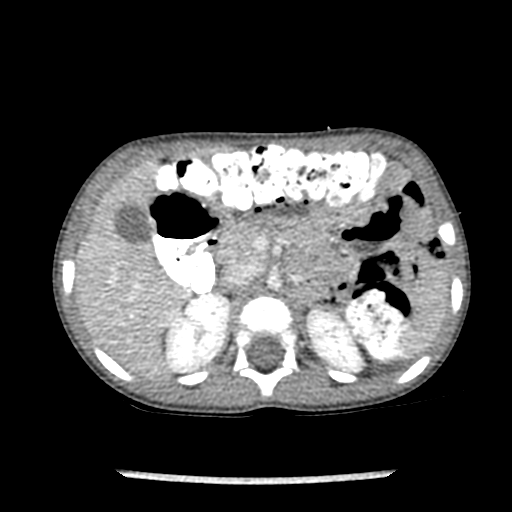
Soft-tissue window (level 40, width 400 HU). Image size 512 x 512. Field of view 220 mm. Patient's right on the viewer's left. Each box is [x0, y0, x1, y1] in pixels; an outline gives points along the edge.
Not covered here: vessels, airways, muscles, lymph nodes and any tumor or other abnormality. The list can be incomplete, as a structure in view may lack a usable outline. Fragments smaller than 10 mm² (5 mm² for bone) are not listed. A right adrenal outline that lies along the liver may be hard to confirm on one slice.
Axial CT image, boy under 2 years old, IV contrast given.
Outlined structures:
Liver: outline 146,160 154,160 157,167 151,176 151,189 143,195 145,209 131,202 122,204 113,212 113,227 131,245 151,244 164,274 172,282 193,292 165,329 164,362 171,377 160,381 142,378 103,351 88,333 73,295 76,255 100,200 115,181; [174, 147, 240, 159]; 25.7 cm²
Gallbladder: outline 127,204 138,207 147,215 151,225 153,236 150,241 140,244 132,243 124,238 116,229 114,225 115,215 121,207; 2.2 cm²
Large intestine: outline 261,143 299,149 304,153 378,150 409,170 395,190 419,211 428,209 435,225 433,233 412,241 430,259 443,266 419,282 414,298 412,329 397,342 400,349 416,355 416,358 390,364 375,361 355,339 346,321 345,305 356,261 328,237 328,232 336,224 354,219 357,212 352,206 334,211 308,195 281,202 255,203 239,214 219,238 212,255 218,271 212,290 197,294 191,287 168,277 152,244 155,231 146,200 153,189 153,177 158,168 163,163 181,158 200,158 209,162 213,154 234,153; 54.9 cm²
Right kidney: outline 206,293 221,294 230,302 230,317 225,339 216,355 207,364 190,373 176,374 170,370 166,360 165,343 168,328 177,314 192,299; 7.2 cm²
Duodenum: [215, 246, 250, 263]; outline 289,250 296,250 304,254 311,258 315,262 315,264 303,272 295,273 288,271 281,266 270,263 270,258 280,257; 2.2 cm²
Pancreas: outline 234,226 247,226 250,229 253,236 253,242 251,245 225,245 221,242 221,239; 1.0 cm²
Small intestine: outline 305,196 324,204 331,212 347,208 355,211 350,220 336,222 326,231 326,238 354,261 348,275 349,289 340,312 301,308 294,300 288,274 307,272 317,264 315,259 294,247 287,249 288,240 284,237 271,235 252,223 237,222 240,215 256,205 296,201; outline 408,177 414,177 421,185 427,200 427,207 422,209 418,208 409,197 398,191 397,187 399,183; outline 434,234 438,237 447,251 447,259 444,262 439,262 433,259 414,241; 14.1 cm²
Spinal canal: outline 261,334 269,334 276,338 280,347 279,361 268,368 264,368 257,365 250,358 249,354 249,347 251,341 256,336
Left kidney: outline 312,310 331,312 342,318 364,360 365,367 361,371 349,373 335,369 323,361 315,352 310,341 306,323 306,317; 4.5 cm²
Spleen: outline 437,272 448,281 448,296 441,325 433,340 427,345 423,345 418,349 408,349 400,345 400,342 413,332 419,288 425,280; 3.8 cm²
Bones: [62, 260, 74, 292]; outline 96,349 102,351 110,357 131,377 131,379 125,380 112,373 105,367 98,358 95,352; [178, 371, 207, 384]; outline 261,296 274,298 286,306 291,318 286,329 295,337 292,347 297,368 293,368 289,374 281,377 269,395 264,395 255,381 241,375 239,370 234,369 239,351 236,338 241,330 250,334 248,342 242,346 248,368 267,375 283,367 282,363 287,350 283,344 281,334 278,331 272,333 265,329 252,331 240,321 239,317 244,306; [329, 370, 355, 382]; [398, 356, 429, 382]; [438, 223, 454, 244]; [451, 278, 462, 311]
Skin surface: outline 341,127 378,128 413,142 432,162 458,213 469,257 470,294 459,334 436,371 417,388 396,399 368,409 337,414 258,410 227,417 178,415 137,402 103,381 83,360 68,337 57,310 52,281 54,251 62,223 92,171 117,148 147,136 202,131 260,134